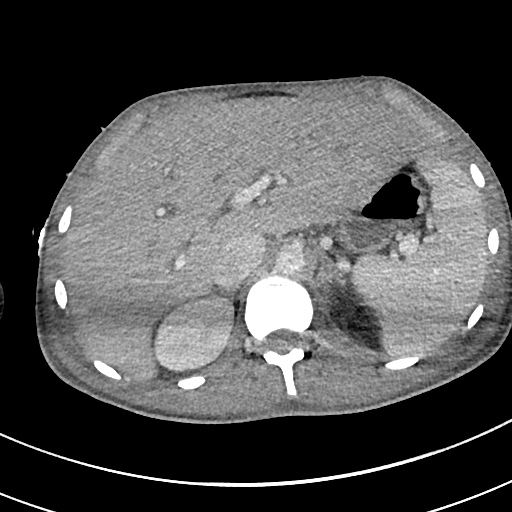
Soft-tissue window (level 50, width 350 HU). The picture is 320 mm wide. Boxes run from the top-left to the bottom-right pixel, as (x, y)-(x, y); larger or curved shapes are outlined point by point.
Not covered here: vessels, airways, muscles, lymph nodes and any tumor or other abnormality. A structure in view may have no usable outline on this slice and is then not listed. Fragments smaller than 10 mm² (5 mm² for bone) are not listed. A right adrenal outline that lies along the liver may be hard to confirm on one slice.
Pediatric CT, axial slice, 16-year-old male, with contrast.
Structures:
The liver is at outline (352, 95) (374, 98) (398, 111) (455, 153) (459, 163) (438, 155) (418, 156) (389, 173) (332, 223) (290, 233) (267, 234) (259, 259) (237, 284) (176, 303) (155, 320) (150, 332) (156, 369) (153, 377) (139, 381) (130, 379) (82, 347) (65, 282) (66, 249) (84, 194) (105, 164) (128, 140) (155, 121) (196, 104) (260, 98) (323, 101); 213.7 cm². The right kidney is at outline (210, 296) (226, 298) (233, 309) (231, 330) (221, 352) (211, 361) (184, 371) (173, 370) (161, 364) (155, 356) (154, 343) (164, 318) (182, 305); 17.5 cm². Spinal canal at (270, 329)-(294, 353). Left adrenal gland: outline (320, 250) (322, 250) (328, 256) (344, 277) (345, 284) (343, 286) (339, 285) (331, 279) (327, 279) (320, 285) (318, 285) (316, 276) (320, 268) (320, 259) (318, 254); 2.3 cm². Stomach at outline (404, 170) (415, 175) (425, 190) (427, 210) (422, 222) (412, 231) (376, 251) (354, 253) (345, 250) (337, 236) (343, 217) (392, 173); 18.9 cm². Spleen at outline (424, 157) (438, 157) (450, 162) (461, 169) (473, 184) (485, 220) (485, 271) (474, 303) (446, 339) (420, 352) (392, 355) (384, 346) (377, 313) (354, 287) (353, 271) (365, 256) (380, 255) (402, 261) (422, 249) (433, 237) (436, 226) (432, 189) (416, 166) (417, 159); 57.0 cm². Bones at (55, 280)-(66, 307); (58, 207)-(71, 232); (94, 360)-(120, 379); (178, 376)-(204, 389); outline (270, 276) (286, 278) (299, 284) (307, 292) (312, 308) (311, 319) (308, 326) (301, 332) (281, 327) (269, 332) (259, 340) (253, 336) (246, 323) (247, 296) (254, 284); outline (294, 348) (301, 349) (303, 351) (303, 357) (292, 364) (292, 379) (295, 388) (295, 394) (289, 394) (287, 391) (286, 383) (281, 368) (278, 365) (268, 363) (264, 357) (264, 354) (269, 351) (273, 351) (277, 354) (285, 355); (386, 357)-(417, 369); (468, 305)-(482, 327); (470, 164)-(484, 186); (488, 229)-(498, 253). The skin surface is at outline (350, 76) (384, 76) (411, 86) (466, 132) (495, 172) (510, 201) (511, 211) (511, 330) (500, 347) (466, 375) (380, 409) (347, 415) (288, 415) (215, 425) (143, 417) (91, 397) (61, 379) (46, 361) (36, 330) (38, 235) (66, 175) (101, 130) (131, 104) (159, 92) (214, 84).